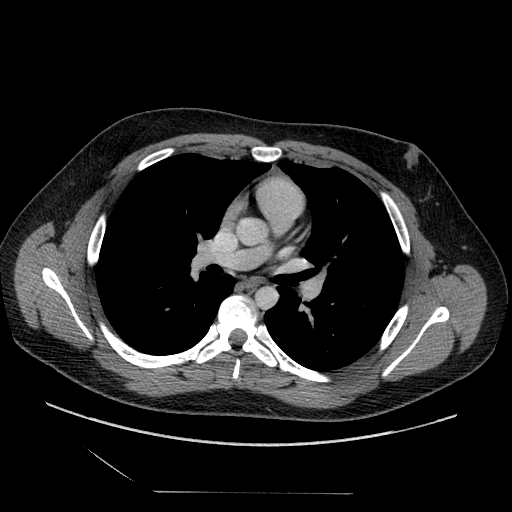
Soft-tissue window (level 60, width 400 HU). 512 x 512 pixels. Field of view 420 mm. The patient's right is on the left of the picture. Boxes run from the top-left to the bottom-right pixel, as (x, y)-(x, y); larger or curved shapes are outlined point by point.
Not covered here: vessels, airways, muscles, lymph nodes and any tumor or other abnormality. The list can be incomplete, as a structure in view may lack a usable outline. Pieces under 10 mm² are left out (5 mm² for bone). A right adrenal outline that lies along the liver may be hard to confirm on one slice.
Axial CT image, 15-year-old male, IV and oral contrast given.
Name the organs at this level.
Spinal canal, right lung, left lung and esophagus.
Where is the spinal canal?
Outline (237, 329) (245, 331) (248, 339) (246, 343) (240, 346) (232, 345) (228, 341) (228, 337) (231, 332).
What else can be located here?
Right lung: outline (181, 154) (198, 154) (216, 160) (245, 160) (266, 164) (268, 168) (247, 182) (228, 203) (212, 237) (206, 239) (199, 231) (195, 232) (197, 244) (189, 262) (189, 277) (195, 283) (201, 273) (206, 272) (211, 264) (216, 264) (223, 274) (228, 274) (235, 281) (231, 292) (221, 300) (207, 331) (196, 343) (176, 353) (157, 355) (133, 347) (114, 328) (100, 299) (96, 267) (110, 216) (127, 186) (149, 166)
Left lung: outline (283, 162) (312, 168) (338, 168) (364, 184) (385, 209) (403, 259) (399, 300) (379, 338) (362, 355) (334, 369) (313, 369) (293, 359) (272, 338) (264, 320) (264, 315) (280, 299) (280, 284) (274, 278) (316, 267) (303, 253) (312, 235) (312, 206) (304, 190) (280, 166) with a hole (346, 234) (348, 238) (338, 249) (341, 239) with a hole (336, 250) (338, 257) (328, 269) (322, 291) (309, 304) (314, 317) (312, 331) (306, 321) (307, 316) (297, 310) (300, 300) (286, 286) (296, 285) (301, 279) (314, 274)
Esophagus: (244, 279)-(260, 288)
Skeleton: outline (44, 268) (50, 269) (57, 276) (71, 302) (76, 315) (88, 331) (91, 338) (89, 338) (79, 326) (66, 300) (62, 295) (46, 284) (42, 274); outline (102, 214) (105, 215) (104, 230) (97, 258) (95, 261) (90, 262) (88, 259) (88, 245) (92, 232); outline (232, 296) (244, 298) (243, 303) (255, 316) (254, 326) (256, 328) (264, 326) (270, 338) (289, 358) (323, 376) (326, 381) (309, 380) (283, 370) (277, 359) (275, 365) (268, 365) (251, 351) (243, 349) (247, 334) (238, 327) (229, 333) (227, 339) (230, 348) (205, 361) (199, 363) (190, 358) (178, 363) (148, 368) (122, 357) (112, 347) (100, 326) (100, 323) (103, 324) (113, 336) (141, 354) (150, 356) (180, 354) (199, 343) (210, 328) (220, 322) (220, 307) with a hole (218, 333) (220, 337) (198, 354) (199, 349) with a hole (255, 334) (260, 338) (264, 336) (267, 338) (263, 341) (270, 351) (254, 339); outline (169, 148) (171, 148) (173, 151) (168, 155) (139, 169) (138, 167) (140, 163) (146, 157) (155, 152) (159, 152) (161, 150); (233, 360)-(239, 377); outline (254, 147) (275, 147) (280, 150) (280, 155) (275, 159) (267, 161) (257, 159) (252, 154) (252, 149); outline (405, 306) (407, 307) (407, 312) (403, 323) (392, 340) (384, 348) (382, 348) (381, 344) (384, 331) (396, 313); outline (383, 193) (391, 199) (402, 217) (409, 240) (408, 251) (405, 251) (400, 244) (394, 224) (383, 200); outline (442, 306) (447, 309) (449, 314) (448, 318) (444, 321) (431, 323) (423, 331) (419, 339) (408, 353) (387, 374) (384, 375) (383, 373) (385, 370) (414, 342) (420, 331) (433, 313) (439, 307)
Outer skin contour: outline (162, 108) (205, 108) (272, 122) (348, 126) (402, 140) (419, 148) (440, 171) (486, 238) (507, 283) (503, 318) (488, 358) (476, 370) (445, 389) (385, 415) (349, 423) (297, 423) (237, 416) (192, 417) (129, 407) (76, 385) (27, 353) (14, 337) (2, 295) (1, 238) (37, 192) (96, 135) (127, 116)